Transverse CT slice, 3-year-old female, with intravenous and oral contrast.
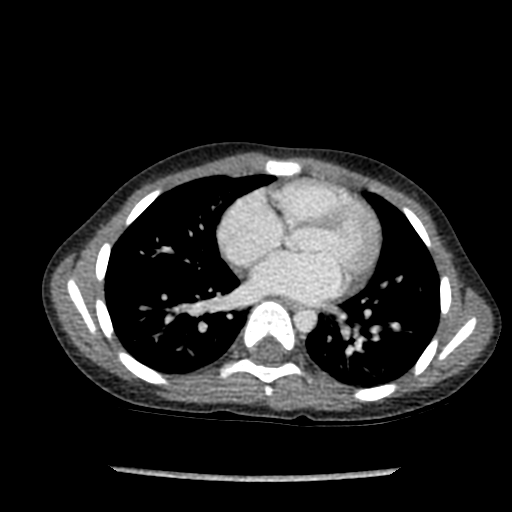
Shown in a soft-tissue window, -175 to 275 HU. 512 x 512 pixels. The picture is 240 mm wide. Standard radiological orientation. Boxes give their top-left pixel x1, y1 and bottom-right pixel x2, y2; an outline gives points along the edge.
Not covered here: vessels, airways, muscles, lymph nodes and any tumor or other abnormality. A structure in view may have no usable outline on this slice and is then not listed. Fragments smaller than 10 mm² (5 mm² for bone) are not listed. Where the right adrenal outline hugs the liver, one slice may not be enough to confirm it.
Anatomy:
| Structure | Location |
|---|---|
| Spinal canal | x1=251 y1=338 x2=285 y2=366 |
| Right lung | outline [260, 174, 272, 176, 273, 180, 236, 198, 223, 211, 215, 228, 219, 255, 238, 284, 225, 293, 218, 291, 208, 298, 199, 297, 195, 301, 167, 307, 163, 318, 164, 323, 169, 324, 180, 314, 199, 318, 221, 312, 231, 319, 240, 313, 245, 321, 235, 338, 218, 358, 185, 372, 161, 371, 138, 360, 116, 334, 106, 303, 105, 277, 114, 244, 160, 195, 176, 186, 209, 176, 239, 178] with a hole [200, 320, 208, 325, 203, 333, 197, 329] |
| Left lung | outline [368, 193, 381, 197, 404, 215, 429, 252, 439, 279, 439, 317, 430, 340, 401, 375, 371, 384, 337, 379, 313, 360, 306, 347, 306, 339, 320, 319, 336, 324, 345, 343, 343, 353, 347, 358, 362, 353, 368, 342, 380, 339, 381, 325, 371, 325, 366, 335, 358, 323, 349, 322, 349, 315, 344, 309, 346, 302, 359, 293, 373, 276, 382, 248, 382, 225, 366, 198] with a hole [390, 321, 398, 321, 402, 328, 398, 332, 390, 330, 387, 327] |
| Heart | outline [299, 177, 332, 182, 357, 192, 369, 204, 380, 224, 381, 246, 371, 274, 358, 290, 336, 301, 309, 303, 263, 289, 233, 269, 218, 246, 218, 226, 235, 202, 271, 184] |
| Esophagus | x1=275 y1=298 x2=302 y2=311 |
| Bones | outline [70, 280, 73, 280, 77, 286, 83, 303, 95, 327, 95, 329, 92, 332, 90, 331, 87, 324, 84, 321, 82, 314, 70, 297, 68, 291, 68, 282]; x1=95 y1=244 x2=109 y2=279; x1=96 y1=300 x2=112 y2=336; outline [123, 353, 127, 354, 137, 362, 155, 372, 164, 382, 153, 383, 137, 376, 129, 370, 120, 359, 120, 355]; outline [155, 191, 158, 193, 154, 199, 133, 220, 128, 223, 126, 220, 135, 205, 144, 197]; outline [241, 360, 248, 360, 257, 366, 260, 365, 272, 368, 278, 368, 286, 364, 293, 364, 299, 369, 299, 372, 283, 375, 268, 382, 263, 381, 248, 371, 233, 371, 224, 377, 222, 376, 221, 372, 223, 369]; x1=244 y1=301 x2=293 y2=349; x1=266 y1=161 x2=299 y2=175; x1=356 y1=385 x2=394 y2=400; outline [404, 209, 408, 209, 421, 222, 429, 238, 430, 243, 428, 245, 415, 229, 407, 217]; x1=416 y1=341 x2=437 y2=374; x1=440 y1=277 x2=451 y2=313; outline [472, 318, 475, 319, 472, 331, 444, 358, 440, 359, 440, 354, 444, 348, 459, 330] |
| Skin surface | outline [219, 142, 253, 142, 351, 152, 387, 165, 420, 187, 448, 220, 498, 310, 497, 337, 479, 370, 457, 391, 431, 405, 401, 415, 363, 421, 276, 419, 156, 409, 119, 399, 90, 380, 67, 355, 46, 315, 42, 284, 50, 260, 63, 242, 132, 177, 178, 152] |